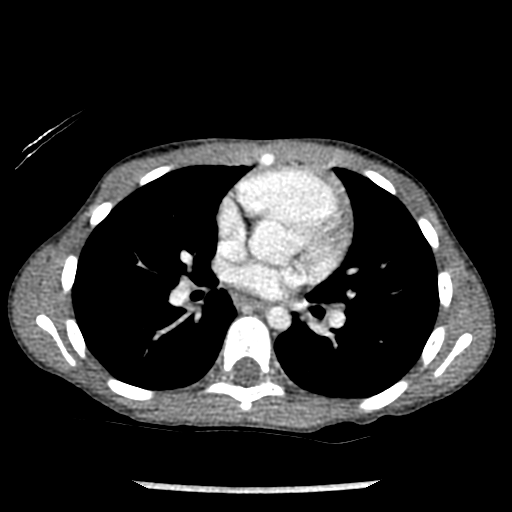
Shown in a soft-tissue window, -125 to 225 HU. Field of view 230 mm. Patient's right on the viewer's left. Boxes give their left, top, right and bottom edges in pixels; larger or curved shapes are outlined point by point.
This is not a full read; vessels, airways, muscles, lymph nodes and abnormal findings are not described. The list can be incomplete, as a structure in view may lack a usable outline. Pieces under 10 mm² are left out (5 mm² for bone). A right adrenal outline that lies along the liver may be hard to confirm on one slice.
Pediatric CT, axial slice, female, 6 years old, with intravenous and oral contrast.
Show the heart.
Outline (282, 168) (309, 172) (333, 190) (344, 213) (346, 248) (341, 260) (326, 276) (299, 293) (283, 299) (255, 298) (235, 290) (220, 275) (218, 209) (229, 190) (243, 179); 28.1 cm².
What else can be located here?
- Right lung: outline (192, 166) (242, 166) (245, 169) (225, 192) (213, 216) (217, 232) (215, 250) (208, 267) (217, 282) (212, 286) (205, 278) (205, 282) (199, 285) (192, 280) (194, 259) (198, 255) (195, 250) (183, 247) (177, 256) (185, 270) (167, 290) (166, 300) (182, 312) (155, 329) (130, 323) (124, 326) (150, 332) (149, 341) (157, 342) (190, 318) (199, 325) (206, 297) (213, 290) (225, 291) (235, 315) (225, 330) (213, 362) (198, 379) (176, 387) (149, 389) (119, 379) (90, 350) (76, 317) (72, 289) (80, 256) (96, 227) (137, 190) (166, 174) with a hole (131, 246) (147, 265) (158, 272) (157, 275) (135, 265); left=191, top=290, right=202, bottom=299; 49.2 cm²
- Esophagus: left=229, top=290, right=262, bottom=312
- Spinal canal: left=231, top=356, right=259, bottom=385
- Left lung: outline (337, 169) (366, 178) (402, 204) (429, 245) (437, 282) (435, 319) (417, 358) (389, 386) (362, 397) (328, 395) (302, 387) (285, 371) (274, 348) (278, 337) (298, 320) (317, 336) (326, 338) (334, 351) (338, 350) (337, 331) (348, 319) (346, 302) (342, 299) (312, 301) (308, 298) (342, 267) (354, 241) (354, 208) with a hole (352, 265) (359, 265) (361, 271) (354, 276) (346, 276) (343, 270) with a hole (350, 285) (358, 294) (349, 302) (341, 291); left=312, top=306, right=323, bottom=316; 39.8 cm²
- Bones: outline (39, 315) (44, 315) (51, 321) (65, 350) (75, 362) (73, 365) (70, 364) (65, 358) (53, 336) (36, 322) (36, 318); left=61, top=257, right=76, bottom=290; left=66, top=321, right=84, bottom=356; left=90, top=203, right=111, bottom=223; left=109, top=380, right=149, bottom=400; left=140, top=167, right=168, bottom=183; outline (216, 383) (223, 383) (236, 387) (240, 386) (243, 388) (255, 387) (271, 383) (278, 386) (281, 389) (282, 393) (278, 395) (263, 395) (251, 401) (249, 409) (245, 410) (240, 406) (241, 402) (229, 394) (209, 391) (210, 387); left=224, top=316, right=269, bottom=371; outline (399, 382) (404, 382) (406, 386) (404, 390) (395, 399) (380, 408) (367, 410) (363, 407) (363, 404) (368, 399) (383, 392); left=366, top=171, right=394, bottom=192; left=419, top=219, right=438, bottom=247; left=423, top=328, right=443, bottom=363; outline (465, 333) (471, 335) (472, 338) (469, 344) (455, 355) (444, 370) (438, 376) (436, 376) (434, 374) (436, 370) (449, 355) (458, 339); left=438, top=273, right=452, bottom=305
- Skin surface: outline (290, 137) (329, 138) (376, 152) (414, 176) (434, 199) (481, 277) (493, 308) (495, 338) (492, 349) (481, 369) (466, 384) (447, 397) (410, 413) (367, 423) (340, 424) (297, 435) (247, 429) (157, 427) (109, 409) (44, 370) (27, 356) (8, 317) (7, 299) (12, 282) (27, 258) (72, 217) (114, 164) (146, 148) (182, 140)